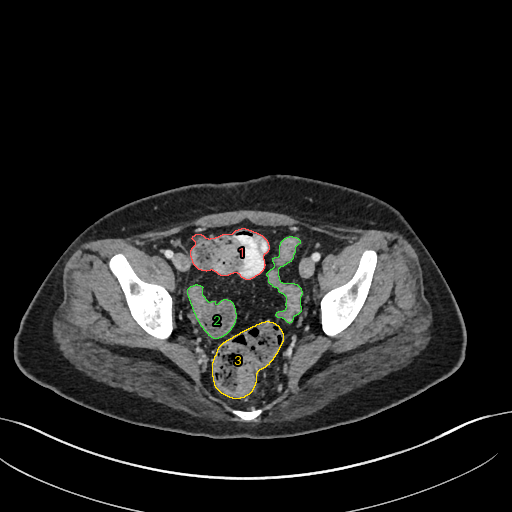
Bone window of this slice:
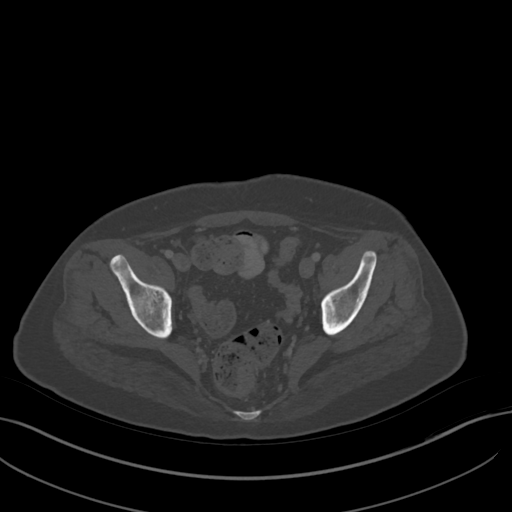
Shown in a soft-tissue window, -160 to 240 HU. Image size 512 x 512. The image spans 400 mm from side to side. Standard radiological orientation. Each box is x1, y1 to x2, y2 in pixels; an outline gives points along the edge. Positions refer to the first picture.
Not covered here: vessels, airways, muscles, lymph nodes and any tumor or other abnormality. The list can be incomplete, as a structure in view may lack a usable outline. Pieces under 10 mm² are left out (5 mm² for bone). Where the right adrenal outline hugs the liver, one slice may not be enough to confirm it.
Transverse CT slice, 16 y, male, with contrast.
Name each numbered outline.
1: small intestine
2: large intestine
3: rectum
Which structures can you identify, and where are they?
| Structure | Location |
|---|---|
| Small intestine | outline [241, 228, 262, 235, 268, 242, 269, 249, 263, 256, 265, 265, 259, 274, 250, 279, 245, 279, 236, 272, 220, 275, 211, 269, 206, 271, 198, 269, 193, 264, 190, 250, 195, 242, 191, 238, 192, 236, 201, 234, 209, 239, 222, 234, 231, 234]; about 18.4 cm² on this slice |
| Large intestine | outline [195, 284, 203, 287, 202, 294, 209, 302, 215, 301, 217, 304, 221, 300, 227, 299, 233, 303, 236, 313, 235, 322, 231, 329, 223, 336, 218, 338, 211, 337, 203, 329, 196, 318, 187, 294, 187, 289]; outline [289, 236, 298, 238, 300, 243, 295, 247, 295, 252, 291, 261, 278, 269, 278, 275, 281, 282, 297, 284, 302, 291, 300, 297, 301, 311, 295, 315, 292, 321, 289, 323, 283, 318, 277, 317, 275, 315, 276, 312, 285, 309, 286, 297, 279, 292, 276, 287, 272, 286, 268, 282, 268, 277, 266, 275, 266, 273, 274, 266, 272, 258, 279, 255, 280, 242]; about 18.5 cm² on this slice |
| Rectum | outline [265, 321, 275, 323, 283, 333, 283, 341, 277, 353, 269, 364, 257, 372, 255, 385, 249, 394, 240, 398, 232, 398, 221, 393, 215, 387, 212, 376, 212, 362, 218, 347, 240, 332]; about 21.7 cm² on this slice |
| Skeleton | outline [117, 254, 121, 254, 126, 259, 134, 273, 142, 281, 161, 286, 170, 296, 172, 300, 172, 329, 167, 337, 157, 338, 153, 336, 132, 316, 121, 285, 110, 267, 110, 260]; x1=234 y1=410 x2=260 y2=419; outline [367, 250, 375, 253, 376, 265, 366, 298, 356, 316, 344, 329, 334, 335, 328, 335, 322, 328, 320, 303, 327, 293, 346, 284, 353, 277, 363, 253] |
| Outer skin contour | outline [278, 174, 320, 180, 368, 194, 394, 208, 407, 221, 445, 279, 465, 325, 465, 355, 450, 375, 424, 391, 354, 423, 279, 439, 210, 439, 145, 427, 99, 413, 33, 381, 20, 370, 14, 356, 14, 340, 24, 313, 58, 259, 94, 222, 121, 206, 173, 188, 240, 182] |